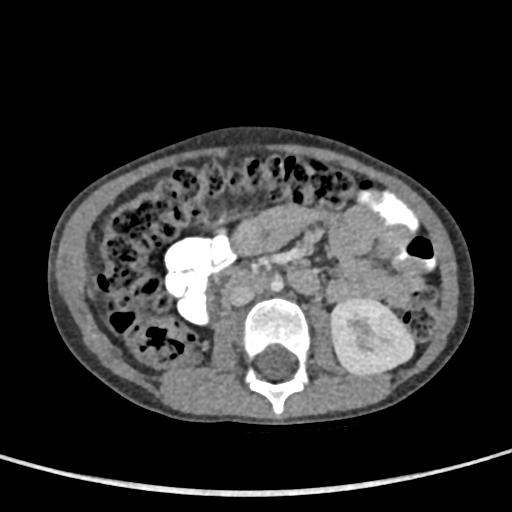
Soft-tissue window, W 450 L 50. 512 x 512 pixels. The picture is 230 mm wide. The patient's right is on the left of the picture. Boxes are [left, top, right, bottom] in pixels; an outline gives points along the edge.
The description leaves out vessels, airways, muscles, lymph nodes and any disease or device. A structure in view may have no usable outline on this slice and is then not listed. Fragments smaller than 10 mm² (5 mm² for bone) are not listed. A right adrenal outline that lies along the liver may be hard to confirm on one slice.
Axial CT, girl aged 4, with contrast.
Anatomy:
Large bowel: outline 274,152 324,159 347,172 373,178 377,187 358,188 353,202 340,210 296,202 272,203 262,192 234,194 213,200 208,219 185,227 176,238 155,248 148,259 171,297 173,312 199,337 197,347 204,359 196,365 161,370 142,365 130,355 125,342 111,333 103,297 94,283 95,275 103,270 99,250 103,239 103,220 123,202 154,188 174,166 200,167 205,162 230,166 242,157; outline 425,285 433,285 439,290 441,297 441,317 433,337 427,342 420,342 402,319 400,314 412,294; area 45.0 cm²
Small bowel: outline 382,188 397,197 416,216 429,233 435,251 436,266 432,275 411,292 398,311 366,294 342,297 329,303 320,294 300,293 287,281 284,272 289,268 308,268 323,282 328,281 337,261 329,251 328,230 320,222 312,224 277,251 241,257 210,273 206,282 207,326 187,321 176,310 174,298 163,282 164,253 174,242 195,234 208,235 218,227 234,226 252,214 279,205 296,204 317,210 345,211 354,205 360,190; area 36.9 cm²
Duodenum: outline 232,267 237,270 238,277 227,292 228,312 227,315 216,326 212,327 208,305 209,281 213,274; area 2.4 cm²
Stomach: outline 256,194 261,194 266,199 266,206 232,213 221,217 213,217 212,205 215,202 236,196; area 1.7 cm²
Left kidney: outline 358,297 379,302 405,326 415,343 409,359 391,369 367,374 351,373 341,365 332,340 331,316 338,302; area 10.1 cm²
Bone: outline 274,298 293,303 301,310 309,339 303,363 307,380 300,391 291,393 284,400 283,409 278,414 274,411 272,403 263,394 251,389 246,380 251,370 258,380 277,385 292,380 300,367 298,357 281,343 269,343 252,356 246,349 245,323 248,314 258,303
Body surface (skin): outline 236,126 280,127 348,144 416,180 442,203 454,219 465,241 473,273 473,308 469,324 443,367 401,401 366,415 320,423 246,425 188,422 158,414 123,397 92,374 66,345 50,307 47,266 54,229 68,204 95,180 136,158 204,132